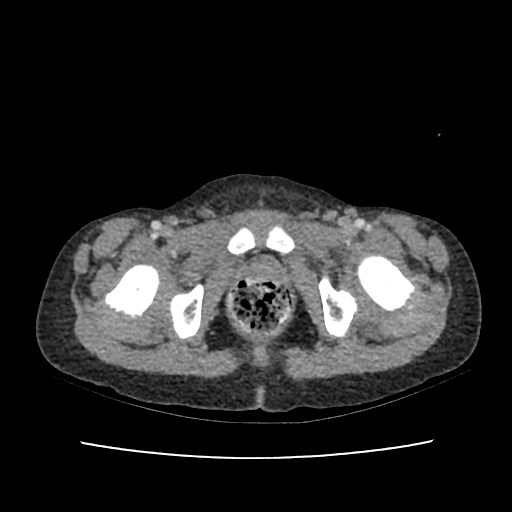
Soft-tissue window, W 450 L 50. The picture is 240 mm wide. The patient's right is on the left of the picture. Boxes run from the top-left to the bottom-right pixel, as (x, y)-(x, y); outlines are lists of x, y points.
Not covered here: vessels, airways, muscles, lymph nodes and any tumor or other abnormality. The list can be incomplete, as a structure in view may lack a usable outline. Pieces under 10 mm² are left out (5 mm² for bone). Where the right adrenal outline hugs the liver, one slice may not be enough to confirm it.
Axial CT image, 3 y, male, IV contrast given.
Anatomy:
- Rectum: outline (249, 275) (283, 280) (291, 286) (296, 297) (291, 321) (277, 337) (267, 342) (254, 342) (242, 337) (232, 328) (226, 316) (225, 295) (229, 285) (234, 280)
- Prostate: (247, 254)-(279, 274)
- Right proximal femur: (105, 264)-(158, 316)
- Left proximal femur: (357, 253)-(413, 311)
- Other bones: (170, 285)-(203, 338); (227, 228)-(255, 254); (266, 226)-(294, 253); (318, 278)-(356, 336)
- Outer skin contour: outline (236, 174) (286, 176) (353, 204) (398, 209) (445, 227) (465, 250) (479, 287) (480, 328) (468, 358) (443, 375) (376, 401) (272, 414) (207, 411) (147, 403) (77, 379) (53, 366) (40, 349) (36, 318) (50, 270) (67, 241) (82, 227) (104, 216) (134, 208) (167, 206) (208, 182)